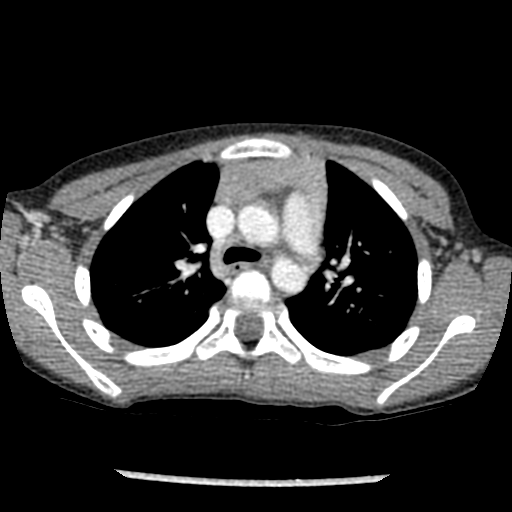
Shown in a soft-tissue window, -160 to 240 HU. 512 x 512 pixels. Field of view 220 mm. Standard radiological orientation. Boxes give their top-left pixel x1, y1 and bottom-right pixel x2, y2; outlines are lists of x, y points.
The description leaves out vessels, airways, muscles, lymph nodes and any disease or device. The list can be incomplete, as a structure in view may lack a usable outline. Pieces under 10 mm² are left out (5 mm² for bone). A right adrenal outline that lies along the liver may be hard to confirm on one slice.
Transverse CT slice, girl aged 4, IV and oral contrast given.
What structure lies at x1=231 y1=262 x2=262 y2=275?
Esophagus.
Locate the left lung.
Outline [329, 162, 357, 177, 392, 210, 409, 234, 416, 261, 415, 300, 403, 328, 383, 345, 348, 354, 326, 351, 308, 340, 292, 322, 287, 304, 307, 287, 316, 273, 323, 277, 325, 292, 335, 289, 326, 304, 330, 307, 356, 280, 352, 273, 347, 272, 352, 262, 352, 230, 339, 254, 329, 257, 327, 252, 325, 226].
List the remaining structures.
- Spinal canal: x1=237 y1=316 x2=263 y2=340
- Right lung: outline [193, 162, 212, 164, 218, 173, 204, 220, 209, 239, 193, 242, 186, 238, 188, 249, 201, 257, 194, 261, 186, 256, 175, 259, 172, 263, 177, 275, 167, 283, 172, 286, 199, 277, 205, 258, 209, 271, 225, 290, 209, 305, 205, 320, 182, 339, 157, 346, 137, 343, 110, 329, 102, 320, 92, 295, 90, 274, 94, 255, 106, 234, 134, 203, 169, 175]
- Thymus: outline [296, 156, 314, 156, 321, 160, 327, 184, 324, 198, 320, 199, 296, 185, 287, 185, 241, 203, 223, 205, 216, 203, 222, 176, 228, 166, 250, 159]
- Bones: outline [26, 286, 37, 286, 47, 294, 52, 304, 57, 328, 63, 339, 84, 361, 92, 368, 103, 374, 120, 389, 117, 394, 113, 395, 100, 389, 86, 371, 66, 350, 45, 318, 35, 308, 24, 301, 22, 297, 22, 289]; x1=75 y1=267 x2=89 y2=304; x1=83 y1=320 x2=112 y2=351; x1=104 y1=195 x2=132 y2=228; outline [214, 306, 219, 314, 219, 321, 198, 341, 192, 352, 187, 357, 179, 361, 157, 365, 139, 365, 127, 359, 127, 357, 133, 352, 138, 352, 145, 349, 173, 346, 183, 341, 197, 331, 207, 321, 210, 316, 210, 311]; outline [229, 309, 237, 312, 234, 318, 233, 334, 240, 345, 240, 350, 238, 352, 233, 352, 226, 349, 220, 350, 210, 357, 201, 359, 198, 356, 196, 348, 200, 346, 220, 328, 223, 323, 224, 315, 226, 311]; x1=222 y1=139 x2=289 y2=158; x1=232 y1=271 x2=269 y2=301; outline [284, 309, 287, 311, 287, 317, 292, 326, 312, 346, 328, 354, 363, 363, 367, 366, 367, 369, 359, 373, 350, 374, 323, 372, 312, 367, 301, 352, 300, 357, 293, 363, 273, 350, 256, 353, 258, 343, 264, 334, 264, 318, 262, 314, 265, 311, 273, 314, 274, 325, 277, 330, 298, 352, 301, 352, 278, 322, 279, 313]; outline [375, 181, 381, 182, 392, 192, 406, 212, 407, 215, 405, 217, 402, 217, 376, 190, 373, 185]; outline [462, 315, 470, 316, 475, 320, 475, 326, 471, 331, 460, 332, 450, 337, 440, 347, 433, 359, 424, 368, 407, 381, 398, 386, 382, 403, 378, 402, 379, 396, 385, 389, 418, 368, 435, 351, 435, 349, 440, 344, 448, 326, 454, 319]; x1=389 y1=327 x2=418 y2=360; x1=418 y1=261 x2=431 y2=301
- Skin surface: outline [235, 122, 297, 122, 360, 128, 413, 146, 451, 173, 479, 224, 493, 236, 510, 243, 511, 249, 507, 301, 510, 305, 489, 359, 468, 391, 422, 411, 391, 416, 361, 415, 326, 407, 263, 406, 226, 400, 164, 400, 113, 408, 70, 393, 45, 380, 27, 365, 1, 306, 4, 301, 0, 282, 1, 208, 6, 201, 16, 192, 44, 180, 68, 164, 101, 150, 167, 132]